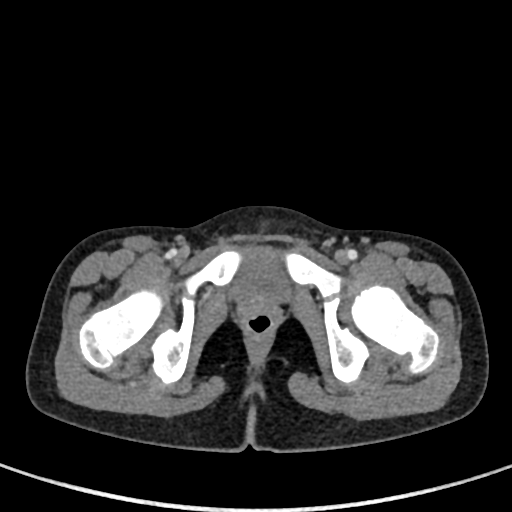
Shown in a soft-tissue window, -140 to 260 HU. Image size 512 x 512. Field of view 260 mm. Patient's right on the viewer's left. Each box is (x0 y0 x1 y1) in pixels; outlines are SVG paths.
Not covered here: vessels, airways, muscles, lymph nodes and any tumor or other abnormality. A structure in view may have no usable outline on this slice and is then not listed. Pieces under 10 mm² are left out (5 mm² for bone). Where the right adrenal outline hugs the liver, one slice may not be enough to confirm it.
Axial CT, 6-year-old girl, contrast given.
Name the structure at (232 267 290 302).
Bladder.
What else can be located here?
- Rectum: (246 313 272 342)
- Upper right femur: outline M138 292H151L161 300V306L154 321L139 339L119 353L113 354L109 365L100 367L93 365L82 353L80 331L83 325L95 314Z
- Upper left femur: outline M374 287L391 289L414 315L437 334L435 356L420 371L414 373L411 370L414 356L410 351L402 354L393 351L369 337L354 321L352 310L355 299L362 291Z
- Remaining bones: outline M186 299L190 300L193 305V326L185 368L179 378L171 382H165L154 369L153 346L161 334L168 330L176 331L180 328L184 315L183 302Z; outline M225 252H233L239 258L237 267L231 278L226 283L220 285L211 281H204L193 291H189L187 286L188 281L213 259Z; outline M291 254H298L306 258L339 280V288L333 296L338 302L335 314L337 323L360 340L367 349L363 365L357 376L351 381L339 379L332 368L324 320V306L331 298L324 295L314 284L300 283L293 279L287 263V258Z
- Body surface (skin): outline M244 206L284 207L333 226L411 234L448 251L473 287L485 329L487 383L473 410L457 421L430 431L361 447L312 453L257 450L209 453L158 447L93 433L53 419L34 405L26 387L30 343L48 284L59 263L76 244L107 229L188 226Z